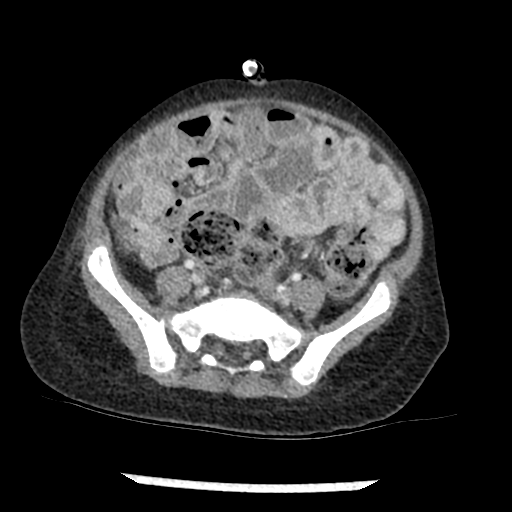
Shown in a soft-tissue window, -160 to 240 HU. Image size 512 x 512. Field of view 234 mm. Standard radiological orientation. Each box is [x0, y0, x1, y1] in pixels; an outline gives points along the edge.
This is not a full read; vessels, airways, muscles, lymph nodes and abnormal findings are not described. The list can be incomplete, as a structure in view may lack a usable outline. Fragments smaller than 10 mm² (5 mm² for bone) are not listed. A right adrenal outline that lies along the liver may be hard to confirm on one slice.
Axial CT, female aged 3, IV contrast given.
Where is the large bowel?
At [109, 211, 131, 255]; outline 200,208 232,214 243,226 263,216 271,218 284,236 281,248 285,253 285,261 253,287 237,282 228,266 203,268 181,249 177,240 180,224; outline 344,222 361,223 370,227 373,239 367,242 367,248 376,267 366,283 352,297 338,302 332,299 324,288 322,264 331,236.
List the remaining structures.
Small bowel: outline 248,104 296,110 314,123 331,127 343,138 354,134 368,141 369,157 376,164 384,162 392,168 405,197 406,233 386,258 375,261 369,243 376,233 367,222 344,220 315,235 289,238 268,214 244,223 227,209 202,205 187,213 175,228 174,240 180,253 177,259 152,269 140,263 132,248 130,223 118,211 112,193 112,181 123,159 143,137 164,124 197,112
Bone: outline 100,246 107,250 113,274 126,295 155,320 158,322 163,320 167,342 175,354 171,369 159,372 151,366 147,346 138,324 132,315 89,270 89,257; outline 219,298 243,298 256,302 297,330 301,334 299,343 283,357 274,360 269,354 267,343 261,338 236,340 205,333 200,338 198,347 194,351 189,350 172,328 172,318 176,314; [202, 354, 216, 365]; [249, 360, 263, 370]; outline 381,283 384,283 389,292 390,302 387,309 343,336 325,357 313,381 307,384 302,384 297,381 292,375 292,368 302,358 309,344 317,336 336,330 353,318 367,303 376,287
Body surface (skin): outline 225,77 246,81 258,90 269,87 275,80 289,78 314,82 338,92 365,111 388,134 421,184 433,223 448,334 443,351 412,397 397,412 384,419 308,437 275,439 145,423 109,415 58,393 35,373 28,362 20,331 24,302 52,252 88,174 111,144 155,105 188,86